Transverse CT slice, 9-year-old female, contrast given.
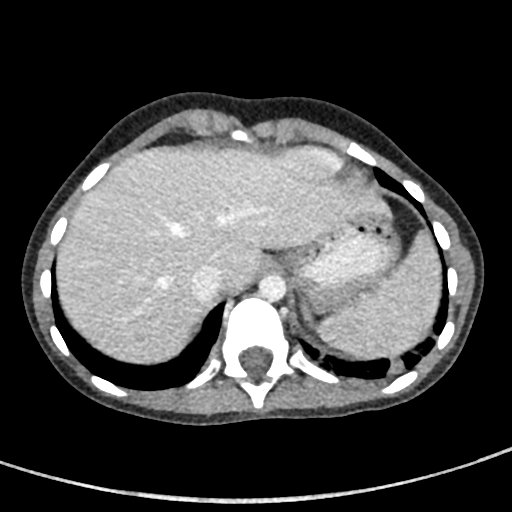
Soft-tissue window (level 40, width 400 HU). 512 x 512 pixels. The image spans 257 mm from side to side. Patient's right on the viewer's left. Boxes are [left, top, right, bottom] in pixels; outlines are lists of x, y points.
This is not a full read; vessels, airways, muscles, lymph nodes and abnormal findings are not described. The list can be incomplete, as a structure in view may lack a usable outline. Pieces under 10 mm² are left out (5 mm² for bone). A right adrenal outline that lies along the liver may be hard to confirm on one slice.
Outlined structures:
Right lung: outline 218,309 221,311 221,317 217,334 193,376 183,383 155,389 121,385 95,373 68,346 56,322 58,316 75,340 89,354 106,364 133,372 153,372 178,364 194,349 200,354 202,350 197,343 204,336 204,329 209,318; 7.8 cm²
Liver: outline 164,147 251,150 314,176 372,190 385,202 391,216 379,213 351,215 337,220 301,245 266,245 254,278 240,289 227,285 217,265 204,264 191,280 191,292 202,311 177,350 170,357 158,361 120,357 88,339 67,316 57,290 56,260 72,216 84,198 125,159 145,150; 99.6 cm²
Spinal canal: [238, 345, 273, 376]
Heart: outline 297,144 314,144 333,149 338,155 359,168 364,174 367,182 365,184 359,184 318,175 284,161 276,157 273,153 280,148; 5.1 cm²
Stomach: outline 368,215 383,216 396,228 401,251 395,266 362,295 330,311 314,313 290,276 286,262 288,251 303,246 340,220; 19.3 cm²
Left adrenal gland: [295, 288, 315, 328]
Spleen: outline 421,229 429,235 440,267 440,301 428,332 411,347 386,356 354,355 322,341 316,326 337,309 381,283 407,255; 21.3 cm²
Left lung: [341, 366, 364, 376]; [376, 171, 406, 195]; 1.2 cm²
Bones: [40, 270, 50, 297]; [50, 326, 68, 355]; [51, 217, 66, 244]; [82, 163, 108, 190]; [91, 376, 125, 396]; outline 213,359 219,362 219,366 217,369 214,367 211,370 211,377 194,388 188,387 188,385 210,365; outline 251,299 265,301 277,312 283,337 287,342 285,362 292,370 291,373 281,374 275,380 266,392 260,407 254,406 251,396 241,385 243,382 248,382 259,386 264,382 272,381 272,377 267,375 273,360 272,351 261,345 243,349 238,354 238,361 246,375 234,377 225,373 226,361 222,350 230,312 240,302; [232, 130, 248, 140]; outline 299,350 310,363 332,375 337,379 337,381 323,381 310,375 301,368 293,365 290,362 290,360; [347, 142, 375, 164]; [383, 371, 416, 393]; [403, 180, 424, 201]; [433, 222, 450, 249]; [438, 322, 454, 348]; [448, 268, 457, 295]
Skin surface: outline 183,92 212,92 250,98 298,96 330,102 378,128 449,193 477,236 483,258 483,287 461,351 434,384 403,403 345,416 189,425 149,419 107,407 80,392 59,373 38,342 24,306 22,266 30,236 54,194 110,128 149,102